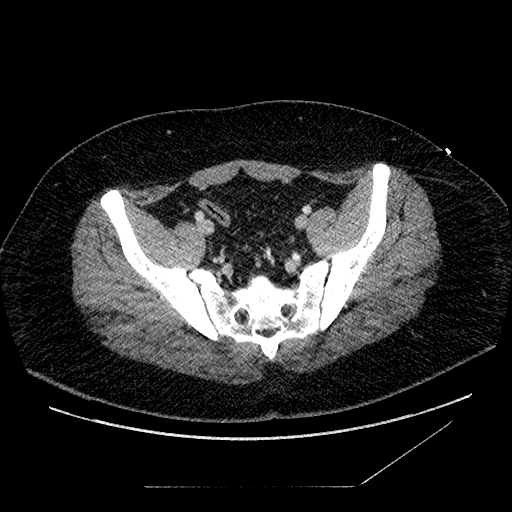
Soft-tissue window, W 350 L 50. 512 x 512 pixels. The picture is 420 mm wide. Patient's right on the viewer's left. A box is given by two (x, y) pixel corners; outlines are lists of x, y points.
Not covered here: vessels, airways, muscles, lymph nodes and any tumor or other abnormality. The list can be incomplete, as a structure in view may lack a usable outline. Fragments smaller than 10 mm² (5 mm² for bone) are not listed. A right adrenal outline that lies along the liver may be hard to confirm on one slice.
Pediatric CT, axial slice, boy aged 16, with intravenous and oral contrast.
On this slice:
- Large bowel: outline (203, 198) (208, 199) (222, 207) (228, 213) (230, 217) (230, 223) (226, 226) (221, 226) (205, 212) (199, 204) (200, 200)
- Bone: outline (377, 164) (383, 164) (389, 170) (385, 229) (381, 239) (332, 321) (326, 327) (301, 337) (283, 339) (271, 357) (252, 341) (237, 341) (224, 333) (212, 339) (192, 326) (127, 260) (118, 233) (101, 204) (106, 193) (112, 190) (119, 193) (139, 247) (158, 266) (180, 267) (187, 275) (195, 270) (207, 271) (222, 290) (245, 290) (256, 278) (264, 278) (279, 289) (293, 283) (299, 285) (306, 268) (321, 261) (330, 265) (334, 254) (352, 248) (362, 238) (370, 215) (373, 169) with a hole (284, 305) (294, 309) (287, 316) (281, 313) with a hole (239, 309) (248, 313) (248, 320) (243, 324) (234, 317) with a hole (268, 327) (277, 330) (268, 338) (256, 331)
- Body surface (skin): outline (267, 100) (327, 102) (398, 122) (446, 150) (499, 195) (509, 215) (511, 272) (509, 295) (493, 346) (480, 357) (436, 379) (367, 407) (326, 417) (250, 425) (200, 425) (128, 413) (79, 397) (34, 376) (24, 363) (8, 318) (1, 290) (0, 246) (44, 173) (60, 157) (88, 138) (139, 116) (172, 110) (225, 108)